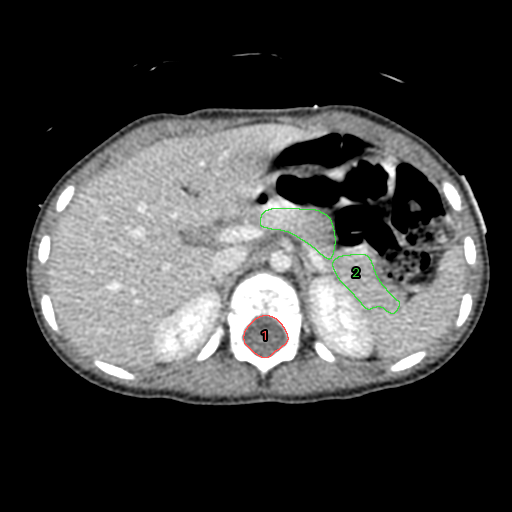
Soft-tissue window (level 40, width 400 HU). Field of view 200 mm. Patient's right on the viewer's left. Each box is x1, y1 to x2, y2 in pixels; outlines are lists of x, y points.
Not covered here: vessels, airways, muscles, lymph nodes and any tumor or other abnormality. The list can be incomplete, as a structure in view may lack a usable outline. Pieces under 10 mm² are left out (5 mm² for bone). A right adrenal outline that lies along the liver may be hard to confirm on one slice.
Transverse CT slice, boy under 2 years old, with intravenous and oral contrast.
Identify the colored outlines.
1: spinal canal
2: pancreas
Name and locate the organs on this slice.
Liver at outline [251, 124, 284, 124, 321, 133, 292, 141, 270, 158, 247, 201, 247, 205, 259, 213, 256, 225, 244, 217, 227, 216, 195, 223, 175, 233, 182, 244, 210, 251, 210, 266, 216, 285, 192, 293, 155, 323, 149, 338, 153, 362, 150, 367, 131, 369, 85, 355, 64, 333, 48, 290, 54, 230, 77, 190, 93, 176, 123, 164, 158, 140, 202, 136]. Right kidney: outline [202, 291, 213, 291, 220, 298, 219, 314, 209, 337, 193, 353, 171, 361, 158, 361, 152, 350, 152, 334, 155, 327, 167, 315]. Spinal canal: x1=243 y1=315 x2=288 y2=357. The duodenum is at outline [264, 177, 267, 178, 267, 187, 270, 193, 274, 197, 277, 197, 284, 202, 288, 203, 291, 207, 271, 206, 260, 210, 254, 209, 249, 205, 251, 195]. Pancreas: outline [271, 208, 315, 209, 326, 214, 331, 220, 335, 236, 334, 250, 331, 258, 324, 257, 309, 244, 287, 231, 261, 226, 261, 214]; outline [350, 254, 365, 254, 369, 257, 381, 283, 399, 301, 399, 306, 394, 313, 390, 313, 379, 306, 370, 309, 365, 308, 339, 280, 333, 269, 332, 262, 338, 256]. Large intestine at outline [340, 130, 381, 144, 430, 177, 455, 226, 457, 243, 438, 258, 433, 283, 405, 301, 400, 300, 382, 281, 364, 242, 365, 231, 388, 214, 388, 200, 395, 183, 394, 168, 389, 159, 382, 155, 363, 155, 338, 168, 286, 168, 266, 175, 270, 160, 285, 146]. Stomach at outline [364, 157, 378, 157, 389, 163, 393, 179, 387, 197, 362, 202, 344, 202, 323, 210, 294, 205, 274, 195, 268, 185, 271, 176, 277, 172, 337, 170]. Left adrenal gland: x1=301 y1=254 x2=316 y2=284. Left kidney at outline [319, 277, 338, 281, 353, 297, 368, 320, 373, 332, 374, 345, 366, 357, 355, 358, 338, 354, 318, 339, 310, 318, 308, 292, 310, 283]. The small intestine is at outline [380, 200, 386, 201, 386, 214, 367, 225, 361, 231, 361, 240, 365, 251, 347, 251, 336, 255, 336, 228, 330, 212, 343, 204, 361, 204]. Spleen at outline [454, 247, 463, 252, 468, 276, 454, 322, 426, 347, 396, 359, 380, 360, 376, 353, 375, 332, 365, 311, 380, 308, 390, 315, 396, 314, 406, 303, 432, 287, 440, 259]. Bones at x1=38 y1=236 x2=50 y2=262; x1=41 y1=295 x2=57 y2=329; x1=56 y1=186 x2=73 y2=211; x1=95 y1=360 x2=133 y2=379; x1=197 y1=328 x2=222 y2=360; outline [261, 273, 280, 278, 292, 288, 297, 298, 298, 313, 301, 316, 295, 354, 291, 359, 280, 361, 264, 372, 249, 361, 236, 358, 232, 350, 228, 322, 229, 313, 235, 312, 231, 302, 237, 287, 245, 280] with a hole [263, 312, 275, 317, 288, 335, 288, 342, 272, 356, 265, 358, 252, 353, 241, 339, 246, 325, 255, 315]; x1=315 y1=342 x2=334 y2=361; x1=391 y1=352 x2=424 y2=371; x1=443 y1=183 x2=460 y2=210; x1=457 y1=294 x2=471 y2=325; x1=464 y1=237 x2=475 y2=264. Skin surface at outline [314, 105, 354, 106, 389, 118, 436, 150, 471, 189, 485, 226, 489, 280, 479, 319, 457, 352, 435, 371, 411, 383, 352, 398, 309, 403, 201, 405, 141, 398, 100, 387, 71, 369, 54, 352, 40, 330, 30, 302, 26, 277, 28, 245, 34, 222, 57, 181, 109, 136, 145, 116, 207, 108].